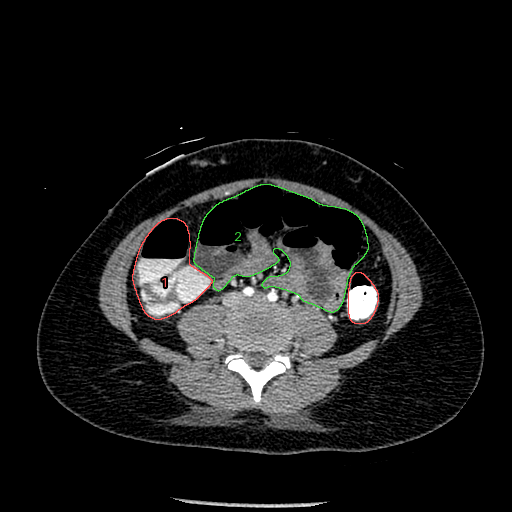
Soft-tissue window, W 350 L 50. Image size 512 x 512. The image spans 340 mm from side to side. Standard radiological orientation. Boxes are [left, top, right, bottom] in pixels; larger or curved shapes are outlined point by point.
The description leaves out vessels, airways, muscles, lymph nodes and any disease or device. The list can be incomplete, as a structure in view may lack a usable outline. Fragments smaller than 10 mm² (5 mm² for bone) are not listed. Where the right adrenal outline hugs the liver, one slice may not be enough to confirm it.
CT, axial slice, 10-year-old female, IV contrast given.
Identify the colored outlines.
1: large intestine
2: small intestine
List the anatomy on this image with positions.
[{"structure": "large intestine", "location": ["outline 166,218 177,218 185,223 190,241 189,263 207,275 212,282 195,300 175,313 154,319 142,309 132,274 145,237 158,222", "[348, 272, 378, 323]"]},
{"structure": "small intestine", "location": ["outline 260,184 278,186 323,205 345,208 361,220 368,249 352,268 343,301 337,310 330,312 303,301 293,292 261,285 267,277 281,275 289,268 287,256 278,248 273,250 279,259 275,264 250,276 237,274 218,291 213,287 214,278 194,263 198,233 206,214 219,202"]},
{"structure": "bones", "location": ["outline 229,356 239,356 239,359 242,359 251,370 256,372 263,370 274,360 276,356 286,356 289,360 289,366 281,373 272,376 262,386 259,397 260,399 259,401 256,401 253,398 251,386 244,377 239,372 234,371 228,367 226,359"]},
{"structure": "skin surface", "location": ["outline 242,138 301,138 351,156 390,182 443,245 477,307 483,331 483,364 467,399 441,427 407,443 374,451 265,455 160,445 109,433 67,410 49,392 40,374 36,355 38,324 48,295 72,255 117,201 151,169 178,154"]}]